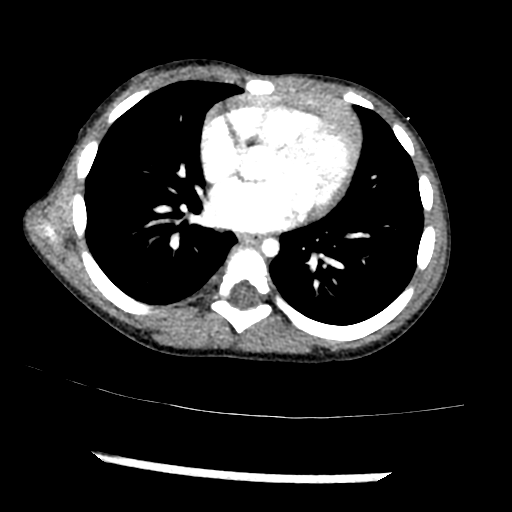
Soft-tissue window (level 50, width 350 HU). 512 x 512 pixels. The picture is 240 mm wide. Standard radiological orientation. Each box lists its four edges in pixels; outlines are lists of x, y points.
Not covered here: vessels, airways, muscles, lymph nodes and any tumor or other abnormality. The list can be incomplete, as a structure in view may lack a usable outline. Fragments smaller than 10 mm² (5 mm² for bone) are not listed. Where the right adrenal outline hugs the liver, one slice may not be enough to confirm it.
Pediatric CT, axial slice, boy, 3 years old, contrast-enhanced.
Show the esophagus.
At left=243, top=234, right=262, bottom=245.
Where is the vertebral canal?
At left=229, top=280, right=259, bottom=310.
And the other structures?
Right lung: outline (179, 82) (227, 84) (238, 91) (218, 99) (203, 114) (197, 142) (197, 163) (202, 182) (191, 180) (198, 206) (193, 207) (184, 200) (176, 208) (171, 203) (152, 205) (149, 211) (156, 217) (128, 231) (129, 239) (122, 247) (126, 248) (135, 235) (145, 230) (170, 225) (169, 233) (161, 231) (147, 237) (137, 257) (140, 260) (153, 243) (166, 236) (171, 253) (163, 274) (165, 279) (184, 239) (183, 231) (187, 232) (190, 227) (206, 228) (222, 236) (231, 233) (235, 240) (223, 260) (196, 289) (178, 299) (160, 303) (131, 295) (100, 266) (86, 234) (86, 181) (100, 146) (116, 121) (151, 94) with a hole (181, 159) (187, 164) (187, 183) (179, 180) (173, 172) with a hole (148, 160) (154, 165) (155, 176) (140, 172) (150, 168) with a hole (163, 183) (182, 195) (178, 198) (171, 194)
Heart: outline (261, 104) (293, 106) (330, 123) (351, 146) (353, 170) (339, 198) (305, 223) (263, 233) (216, 227) (206, 215) (209, 189) (201, 151) (203, 127) (232, 110)
Thymus: outline (296, 90) (328, 94) (340, 98) (350, 105) (361, 126) (361, 144) (357, 159) (351, 142) (334, 124) (318, 113) (298, 105) (275, 101) (261, 102) (234, 107) (204, 120) (205, 113) (211, 107) (234, 94) (251, 93) (261, 95)
Left lung: outline (360, 109) (376, 114) (388, 126) (411, 161) (421, 204) (421, 232) (415, 264) (403, 288) (383, 308) (364, 319) (352, 323) (331, 323) (315, 319) (291, 304) (272, 278) (270, 267) (282, 251) (284, 234) (327, 218) (350, 194) (366, 142) with a hole (381, 169) (384, 171) (378, 178) (380, 182) (371, 190) (369, 187) (373, 182) (367, 177) with a hole (358, 230) (369, 231) (372, 237) (369, 240) (339, 238) (346, 231) with a hole (310, 249) (323, 251) (346, 265) (343, 272) (329, 270) (340, 284) (338, 288) (325, 271) (320, 269) (318, 272) (336, 298) (330, 297) (321, 287) (321, 296) (309, 301) (313, 290) (303, 262) with a hole (366, 253) (372, 255) (364, 268) (357, 256)
Bone: left=71, top=194, right=86, bottom=235; outline (93, 141) (97, 145) (95, 156) (93, 158) (93, 161) (88, 172) (85, 176) (80, 178) (77, 174) (77, 163) (79, 156) (84, 148) (90, 142); outline (84, 252) (86, 252) (92, 258) (106, 277) (119, 290) (134, 301) (146, 306) (148, 310) (147, 312) (142, 314) (131, 313) (123, 310) (110, 301) (97, 288) (88, 275) (83, 263) (82, 254); outline (143, 90) (148, 91) (138, 101) (115, 119) (110, 122) (108, 120) (110, 113) (119, 103) (132, 94); outline (220, 300) (224, 300) (232, 307) (242, 311) (253, 309) (263, 304) (268, 305) (271, 310) (264, 318) (253, 323) (242, 331) (238, 332) (223, 316) (212, 308) (212, 304); outline (246, 248) (256, 251) (262, 258) (266, 268) (265, 277) (267, 279) (267, 286) (269, 289) (265, 293) (261, 293) (247, 279) (241, 279) (230, 288) (226, 295) (221, 294) (220, 286) (223, 281) (223, 277) (227, 272) (228, 264) (232, 256) (239, 250) (244, 250); left=246, top=79, right=274, bottom=96; outline (410, 288) (413, 291) (411, 297) (392, 319) (375, 331) (353, 340) (330, 340) (310, 334) (296, 326) (277, 303) (277, 299) (279, 298) (303, 316) (317, 322) (336, 326) (347, 326) (362, 322) (378, 314); left=344, top=91, right=372, bottom=108; left=393, top=125, right=414, bottom=154; left=417, top=226, right=435, bottom=269; left=419, top=175, right=433, bottom=210
Body surface (skin): outline (191, 59) (224, 62) (259, 73) (306, 73) (347, 80) (384, 100) (416, 132) (443, 191) (449, 220) (449, 259) (434, 298) (396, 339) (361, 357) (322, 363) (266, 362) (164, 353) (134, 341) (97, 316) (56, 278) (35, 253) (24, 230) (26, 213) (56, 178) (90, 116) (118, 87) (134, 76) (156, 66)